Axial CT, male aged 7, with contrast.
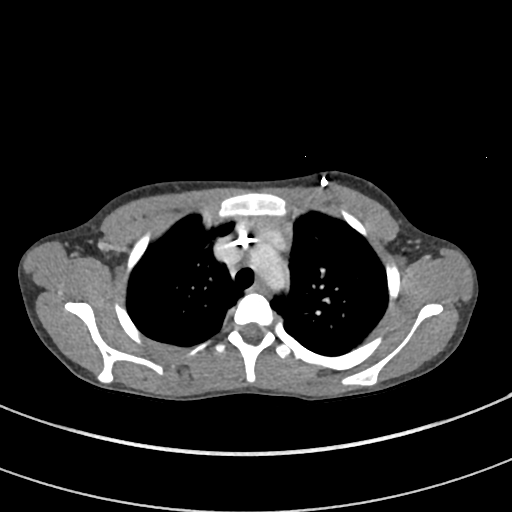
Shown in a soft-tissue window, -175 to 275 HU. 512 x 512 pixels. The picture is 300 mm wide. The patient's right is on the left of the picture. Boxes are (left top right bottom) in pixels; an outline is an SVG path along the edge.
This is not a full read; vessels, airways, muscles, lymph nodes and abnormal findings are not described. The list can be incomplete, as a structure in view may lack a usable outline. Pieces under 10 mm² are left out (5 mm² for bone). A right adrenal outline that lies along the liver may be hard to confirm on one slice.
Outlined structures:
The spinal canal is at (242 323 261 341). Right lung at outline M193 214L201 218V225L206 231L232 224L228 233L215 236L206 246L211 249L214 260L226 268L232 280L239 271L248 268L253 273V281L225 311L217 332L193 345H177L153 339L136 326L126 305L128 282L149 246L178 221Z. Left lung at outline M310 212L340 220L360 234L385 271L387 305L383 314L359 342L339 355H324L304 346L284 328V318L271 305L275 298L286 297L290 292L294 226L301 216Z. The thymus is at (246 218 276 227). Esophagus: (252 280 266 291). The bones are at outline M68 302L86 303L89 305L94 315L98 333L108 346L120 352L145 359L161 367L162 372L160 374L151 367L144 364L128 360H115L111 367L112 379L108 382L101 381L98 376L104 368L102 353L92 339L90 331L84 321L65 308V305Z; outline M116 305L123 309L129 317L138 333L139 342L131 338L125 332L117 316L115 310Z; outline M146 235L148 236V241L144 250L133 265L129 268L128 261L131 252L135 245Z; outline M208 340H211V343L208 346L198 349L192 355L190 353L194 348H197Z; (217 345 223 351); (219 193 285 216); outline M233 331H236L246 344L252 346L259 345L268 332H270L274 336L273 341L262 349L255 359V378L253 381H249L246 377L245 364L241 352L228 339V336Z; (234 293 272 325); outline M278 323H281L283 330L304 348L320 356L330 358L345 355L377 338L380 339V342L364 360L356 365L346 369H335L316 363H310L304 361L301 358H297L292 349H290L284 357H281L276 351V349L284 343L276 333V326Z; (342 211 365 234); outline M428 304H439L442 307V310L438 314H434L424 318L418 324L405 344L379 370L377 373L376 381L374 383L371 385H362L345 384L342 382L345 378L375 365L396 349L411 331L420 310Z; (387 267 400 296). Skin surface at outline M332 171L351 174L375 185L415 226L458 247L475 271L477 298L463 337L449 357L429 372L388 391L336 401L312 402L253 394L158 401L111 393L89 385L68 369L36 333L20 290L18 271L22 257L37 241L83 223L120 194L166 181L279 180Z.